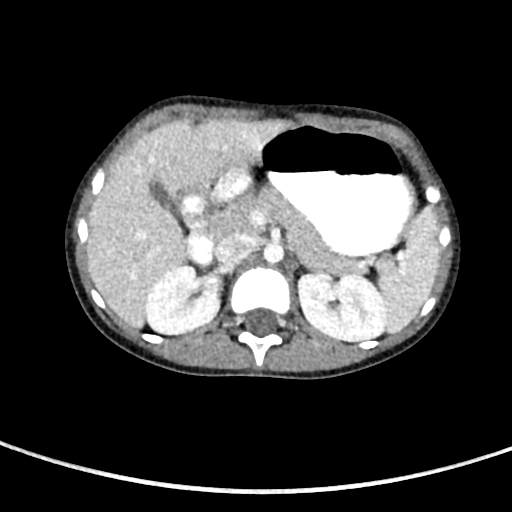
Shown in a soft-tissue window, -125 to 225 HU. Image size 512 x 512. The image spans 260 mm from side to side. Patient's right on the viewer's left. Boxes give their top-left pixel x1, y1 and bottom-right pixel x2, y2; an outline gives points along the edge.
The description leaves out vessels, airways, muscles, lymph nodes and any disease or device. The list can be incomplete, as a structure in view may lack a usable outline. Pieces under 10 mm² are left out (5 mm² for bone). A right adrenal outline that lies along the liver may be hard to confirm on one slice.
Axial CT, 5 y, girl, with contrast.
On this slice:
Liver at outline [207, 120, 282, 120, 293, 123, 263, 138, 252, 163, 232, 163, 206, 182, 187, 188, 176, 198, 160, 177, 148, 180, 150, 199, 174, 216, 183, 234, 186, 261, 171, 267, 153, 282, 145, 299, 144, 324, 141, 328, 133, 327, 110, 307, 91, 277, 87, 248, 92, 206, 116, 160, 141, 137, 173, 122, 186, 121, 194, 128]. Right kidney at outline [181, 266, 190, 266, 195, 270, 194, 284, 188, 298, 196, 299, 207, 284, 217, 282, 220, 287, 219, 307, 210, 321, 197, 328, 177, 334, 160, 333, 154, 330, 147, 320, 148, 295, 158, 279]. Gallbladder at x1=149 y1=178 x2=171 y2=206. Stomach: outline [233, 165, 245, 167, 253, 176, 253, 183, 244, 195, 225, 205, 208, 209, 195, 217, 186, 218, 180, 214, 177, 201, 183, 193, 206, 184, 223, 170]; outline [297, 124, 374, 134, 392, 144, 417, 199, 416, 210, 397, 244, 379, 253, 360, 257, 333, 253, 324, 246, 310, 222, 272, 184, 258, 161, 258, 148, 268, 137]. Duodenum at outline [217, 208, 223, 209, 212, 219, 206, 227, 207, 232, 213, 239, 213, 256, 211, 261, 207, 265, 201, 267, 193, 263, 188, 256, 186, 244, 189, 228, 186, 220, 198, 218]. Pancreas at outline [264, 187, 272, 188, 283, 198, 315, 231, 327, 251, 357, 261, 367, 268, 367, 273, 364, 275, 347, 273, 338, 276, 307, 265, 289, 242, 286, 231, 264, 209, 254, 209, 248, 216, 249, 221, 260, 229, 258, 232, 234, 232, 216, 241, 209, 231, 215, 218, 231, 204]. The spinal canal is at x1=245 y1=308 x2=276 y2=336. Left kidney: outline [304, 275, 312, 275, 333, 284, 347, 275, 367, 279, 375, 287, 385, 306, 386, 321, 383, 331, 370, 339, 350, 341, 317, 329, 305, 316, 299, 300, 297, 284, 299, 278]. Spleen: outline [426, 206, 433, 208, 437, 225, 437, 264, 433, 283, 414, 316, 397, 331, 387, 333, 388, 313, 374, 265, 381, 257, 389, 258, 396, 265, 404, 260, 408, 228]. Bones: x1=78 y1=220 x2=87 y2=241; x1=92 y1=171 x2=103 y2=193; x1=92 y1=290 x2=104 y2=307; x1=142 y1=334 x2=162 y2=343; x1=231 y1=267 x2=289 y2=313; outline [243, 332, 249, 332, 252, 335, 259, 338, 265, 337, 270, 334, 275, 334, 281, 338, 281, 342, 278, 344, 270, 345, 265, 351, 261, 364, 258, 365, 251, 347, 247, 343, 240, 341, 238, 338, 240, 334]; x1=360 y1=341 x2=377 y2=348; x1=422 y1=298 x2=434 y2=314; x1=427 y1=188 x2=439 y2=202; x1=439 y1=228 x2=449 y2=245. The skin surface is at outline [179, 95, 353, 106, 381, 112, 406, 125, 425, 148, 447, 187, 460, 231, 455, 285, 444, 311, 431, 329, 412, 346, 385, 361, 350, 373, 317, 379, 181, 373, 140, 359, 102, 334, 80, 304, 68, 272, 64, 236, 70, 204, 86, 169, 125, 123, 148, 105].